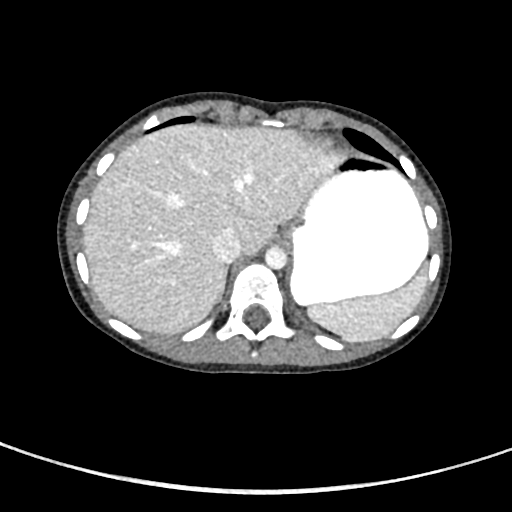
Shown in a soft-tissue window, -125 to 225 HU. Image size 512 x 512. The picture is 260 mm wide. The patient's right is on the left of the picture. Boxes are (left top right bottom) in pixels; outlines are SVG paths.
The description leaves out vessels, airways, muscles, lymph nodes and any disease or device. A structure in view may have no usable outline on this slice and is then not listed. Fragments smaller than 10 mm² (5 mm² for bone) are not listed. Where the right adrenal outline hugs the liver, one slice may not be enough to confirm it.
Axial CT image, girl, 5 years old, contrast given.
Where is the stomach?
Outline M354 155L389 165L407 182L424 219L427 254L410 279L399 287L382 293L300 305L290 292L293 250L282 229L295 218L320 180L343 158Z; about 41.2 cm² on this slice.
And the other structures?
Spinal canal: (243 306 267 329)
Left lung: outline M347 130H354L360 134H364L380 146L392 158V160L383 159L377 155H373L367 151L360 149L346 136L345 132Z; about 1.5 cm² on this slice
Heart: (304 132 344 151); about 1.6 cm² on this slice
Liver: outline M184 125L290 130L297 132L312 150L343 156L309 190L295 215L281 223L260 249L243 253L223 265L215 299L201 320L182 331L158 333L129 325L104 306L90 275L83 235L94 190L117 157L149 134Z; about 87.4 cm² on this slice
Spleen: outline M426 260L425 284L418 302L409 315L383 337L368 341H345L315 322L306 312L308 306L315 304L340 302L399 290L415 277Z; about 10.8 cm² on this slice
Right adrenal gland: outline M225 265H227L228 268L223 295L221 300L218 303H215L219 294Z
Skeleton: (76 199 89 224); (76 253 88 283); (96 154 113 175); (109 319 140 339); (144 115 158 128); (182 321 210 341); outline M253 264L266 267L274 275L282 299L281 315L283 323L292 333L287 337L271 334L263 339H248L242 333H237L221 340L216 334L226 325L230 317L232 311L230 299L236 278L241 271Z with a hole M254 302L261 303L270 313L272 320L257 335L241 320L243 310Z; (263 120 283 126); (315 335 342 349); (392 316 418 338); (400 156 415 178); (424 206 436 228); (429 254 439 280)
Outer skin contour: outline M194 92H229L265 100H315L337 104L377 120L410 148L439 189L451 234L449 275L443 297L429 323L415 338L390 355L354 369L291 374L207 373L169 366L135 353L94 326L79 311L64 281L57 246L58 214L68 184L91 152L125 120L158 101Z